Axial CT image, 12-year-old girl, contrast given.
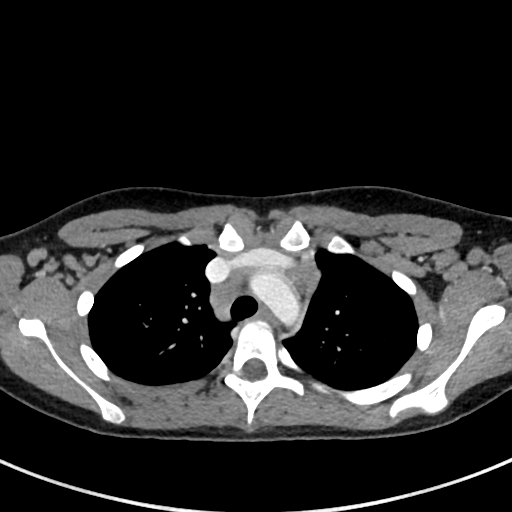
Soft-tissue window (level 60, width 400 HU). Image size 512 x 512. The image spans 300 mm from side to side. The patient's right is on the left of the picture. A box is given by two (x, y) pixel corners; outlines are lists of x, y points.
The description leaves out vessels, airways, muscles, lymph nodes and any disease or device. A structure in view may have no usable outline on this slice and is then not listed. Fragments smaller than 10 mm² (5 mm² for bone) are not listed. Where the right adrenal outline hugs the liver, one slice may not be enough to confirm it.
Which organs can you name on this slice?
Vertebral canal, right lung, left lung, thymus and esophagus.
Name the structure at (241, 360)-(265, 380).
Vertebral canal.
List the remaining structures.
Right lung: outline (171, 243) (187, 247) (203, 245) (213, 252) (203, 273) (209, 284) (209, 305) (218, 321) (229, 322) (232, 305) (242, 297) (247, 299) (247, 315) (230, 329) (229, 348) (205, 374) (172, 383) (141, 383) (118, 375) (104, 362) (92, 344) (88, 317) (96, 295) (114, 274) (139, 256); area 52.3 cm²
Left lung: outline (321, 250) (360, 259) (389, 278) (411, 300) (417, 319) (415, 347) (400, 367) (379, 383) (357, 389) (330, 385) (300, 366) (284, 344) (302, 327) (320, 283) (322, 271) (316, 255); area 42.6 cm²
Thymus: outline (280, 250) (293, 250) (300, 252) (309, 257) (314, 262) (319, 273) (319, 280) (313, 290) (306, 297) (301, 295) (295, 285) (285, 273) (285, 270) (287, 268) (295, 266) (298, 263) (297, 260) (292, 255); area 3.5 cm²
Esophagus: (256, 307)-(281, 327)
Bone: outline (22, 318) (38, 319) (43, 324) (47, 338) (57, 356) (83, 383) (105, 400) (116, 406) (123, 414) (124, 417) (122, 420) (116, 421) (103, 417) (102, 411) (98, 403) (81, 384) (60, 366) (47, 344) (37, 336) (26, 336) (20, 331) (19, 321); (77, 291)-(93, 315); outline (83, 344) (89, 347) (102, 361) (106, 368) (108, 379) (103, 379) (97, 376) (89, 368) (80, 351) (80, 347); outline (136, 245) (141, 245) (143, 247) (142, 251) (128, 262) (120, 266) (116, 266) (115, 262) (117, 258) (121, 254); (219, 224)-(243, 252); outline (258, 321) (264, 322) (268, 326) (267, 329) (273, 338) (277, 370) (282, 376) (297, 381) (302, 386) (303, 393) (299, 394) (286, 387) (276, 386) (272, 388) (260, 400) (253, 411) (251, 421) (248, 422) (248, 409) (245, 402) (224, 380) (228, 374) (234, 374) (249, 382) (263, 380) (268, 375) (265, 363) (258, 357) (247, 359) (237, 371) (233, 368) (240, 332) (248, 323); (278, 348)-(296, 368); (280, 221)-(309, 251); (328, 236)-(352, 252); outline (404, 374) (410, 375) (410, 379) (407, 384) (393, 395) (378, 402) (371, 404) (358, 404) (349, 400) (344, 395) (347, 393) (353, 393) (378, 386) (395, 377); outline (489, 305) (501, 306) (504, 309) (504, 317) (498, 324) (488, 328) (474, 342) (465, 357) (450, 375) (444, 386) (446, 404) (433, 412) (419, 406) (407, 407) (392, 416) (390, 409) (396, 400) (430, 384) (455, 361) (463, 347) (472, 318) (481, 308); outline (394, 271) (403, 274) (412, 282) (415, 287) (415, 293) (409, 293) (395, 282) (392, 277) (392, 273); (417, 323)-(431, 350)
Body surface (skin): outline (135, 186) (245, 196) (343, 186) (384, 186) (510, 216) (510, 392) (452, 423) (410, 435) (376, 439) (247, 442) (132, 439) (101, 435) (45, 415) (1, 393) (1, 235) (24, 228) (84, 198)